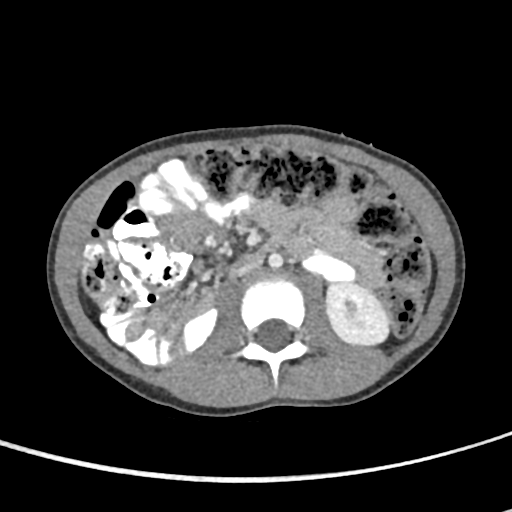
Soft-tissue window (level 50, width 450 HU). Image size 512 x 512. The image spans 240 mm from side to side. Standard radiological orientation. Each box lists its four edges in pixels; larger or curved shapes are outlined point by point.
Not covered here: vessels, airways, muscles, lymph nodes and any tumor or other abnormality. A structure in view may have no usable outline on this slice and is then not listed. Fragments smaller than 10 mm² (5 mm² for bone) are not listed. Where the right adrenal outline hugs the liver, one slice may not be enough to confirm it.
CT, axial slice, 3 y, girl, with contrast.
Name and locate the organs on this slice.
| Structure | Location |
|---|---|
| Large intestine | outline (130, 178) (139, 179) (138, 201) (152, 216) (198, 213) (210, 220) (214, 224) (213, 231) (203, 236) (203, 243) (211, 250) (208, 254) (196, 253) (186, 277) (155, 305) (112, 313) (100, 308) (84, 292) (80, 267) (88, 232) (97, 226) (100, 208) (111, 190) with a hole (99, 227) (111, 230) (123, 259) (121, 262) (109, 256); outline (256, 142) (315, 150) (369, 170) (401, 200) (422, 229) (430, 253) (430, 285) (425, 305) (415, 329) (407, 338) (395, 335) (390, 316) (376, 293) (384, 276) (383, 256) (359, 240) (352, 231) (357, 214) (353, 196) (333, 191) (324, 201) (302, 207) (261, 200) (246, 191) (219, 200) (209, 195) (188, 169) (187, 159) (192, 153) |
| Small intestine | outline (204, 285) (213, 290) (217, 312) (215, 328) (200, 349) (175, 365) (155, 367) (139, 362) (132, 353) (114, 343) (100, 323) (100, 312) (122, 315) (131, 310) (151, 309) (169, 293) (185, 300) (197, 299); left=101, top=230, right=121, bottom=261; outline (170, 158) (181, 158) (205, 193) (219, 202) (227, 202) (245, 193) (259, 202) (297, 210) (322, 204) (333, 193) (349, 196) (355, 203) (355, 213) (350, 222) (352, 236) (377, 252) (383, 261) (376, 290) (350, 279) (326, 282) (318, 273) (302, 266) (302, 261) (311, 257) (317, 247) (324, 246) (320, 241) (307, 235) (271, 235) (249, 215) (234, 215) (226, 238) (219, 243) (215, 223) (200, 211) (153, 214) (140, 202) (141, 178) |
| Duodenum | outline (271, 237) (282, 237) (287, 239) (300, 237) (308, 238) (312, 244) (312, 252) (309, 256) (300, 259) (284, 246) (277, 246) (269, 250) (259, 259) (241, 266) (237, 270) (234, 278) (230, 279) (228, 277) (228, 271) (230, 267) (239, 258) (244, 255) (252, 255) |
| Left kidney | outline (338, 281) (358, 284) (380, 302) (389, 322) (389, 332) (384, 341) (374, 345) (352, 344) (341, 339) (334, 332) (326, 315) (325, 300) (329, 285) |
| Skeleton | outline (295, 341) (300, 342) (307, 349) (301, 355) (293, 358) (284, 359) (279, 363) (276, 382) (274, 380) (270, 365) (265, 360) (251, 359) (244, 356) (241, 353) (237, 354) (250, 342) (261, 346) (269, 352) (276, 353); outline (279, 279) (296, 288) (302, 297) (304, 315) (299, 327) (297, 328) (283, 319) (271, 317) (265, 319) (254, 328) (248, 329) (242, 318) (242, 304) (246, 291) (258, 282) |
| Outer skin contour | outline (269, 124) (309, 126) (349, 136) (403, 159) (432, 182) (449, 207) (463, 244) (463, 288) (453, 319) (439, 342) (414, 367) (382, 390) (354, 403) (329, 407) (277, 407) (225, 417) (195, 415) (154, 403) (93, 364) (62, 327) (50, 297) (46, 269) (48, 245) (56, 219) (68, 198) (87, 178) (141, 144) (186, 131) |